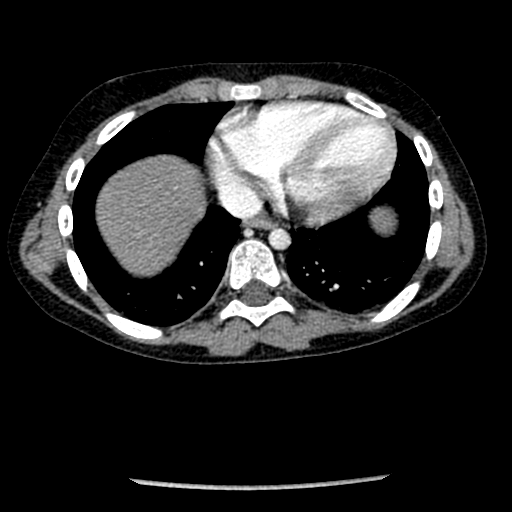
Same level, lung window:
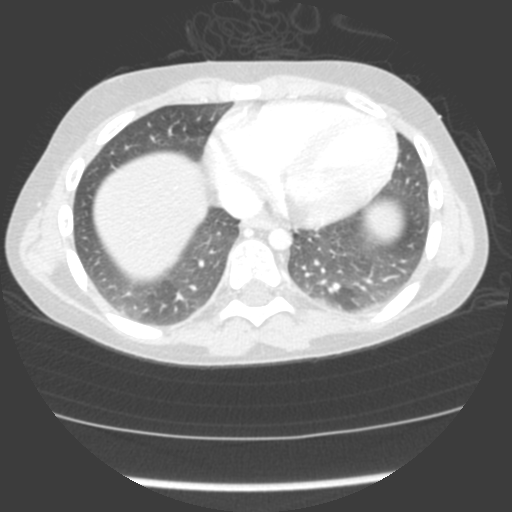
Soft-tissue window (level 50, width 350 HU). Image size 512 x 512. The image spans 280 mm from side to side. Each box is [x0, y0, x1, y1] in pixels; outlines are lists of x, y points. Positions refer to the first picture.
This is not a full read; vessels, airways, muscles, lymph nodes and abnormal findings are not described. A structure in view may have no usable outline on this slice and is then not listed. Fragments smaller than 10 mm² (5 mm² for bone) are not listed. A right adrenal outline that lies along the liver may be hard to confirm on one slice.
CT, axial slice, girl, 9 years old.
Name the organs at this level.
Spinal canal, right lung, left lung, heart, esophagus and liver.
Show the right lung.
Outline 225,102 230,106 213,126 198,160 177,151 146,153 115,167 95,192 95,231 105,252 130,287 166,276 181,258 210,207 221,208 238,221 239,232 227,252 223,272 208,298 179,321 160,324 143,321 135,305 126,307 110,302 84,268 74,243 76,189 86,167 104,145 135,120 163,106.
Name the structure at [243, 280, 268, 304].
Spinal canal.
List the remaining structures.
Left lung: outline 398,134 413,145 425,172 428,211 425,244 415,268 404,282 384,292 371,293 370,300 356,309 345,309 329,301 322,291 314,295 307,283 301,287 291,277 288,261 294,241 292,235 299,230 311,230 318,238 321,228 360,214 368,242 388,244 397,238 404,225 402,209 395,200 380,197 380,194 392,179 394,169 401,166 397,162 400,151 with a hole 370,273 374,282 371,286 362,279 with a hole 323,277 329,284 338,281 340,289 330,294 326,286 317,283 with a hole 354,281 364,284 368,290 363,292 353,285
Heart: outline 286,99 343,104 380,119 393,131 396,146 389,174 374,193 351,211 322,223 291,224 240,211 226,203 213,189 206,172 205,151 220,121 233,110 246,105
Esophagus: [242, 218, 273, 228]
Liver: outline 156,155 177,156 198,168 205,187 205,211 166,267 148,277 138,277 122,265 102,237 96,222 96,201 113,174; [369, 205, 397, 236]
Bones: [58, 205, 72, 235]; outline 78,159 81,159 83,161 83,169 77,184 73,189 69,190 65,182 66,175 70,166; outline 69,250 74,252 77,256 85,273 85,289 80,287 72,275 67,261 67,253; outline 129,112 132,112 133,115 125,125 103,143 97,142 98,136 107,124 117,117; outline 107,314 116,315 133,322 148,326 158,330 160,332 160,335 156,338 138,338 127,334 118,329 108,319; outline 277,297 280,297 286,301 291,306 292,310 277,311 266,317 259,325 256,325 247,317 241,315 229,315 224,318 220,316 222,311 234,300 237,300 249,307 260,307 267,305; [230, 240, 279, 288]; [231, 86, 259, 99]; outline 349,92 361,96 372,102 378,106 385,115 383,117 377,117 357,107 346,97; outline 415,283 418,285 415,294 396,314 386,320 373,321 373,319 405,288; outline 416,136 420,136 423,138 429,146 432,155 432,160 429,165 426,165 424,163 418,152 414,142 414,138; [426, 222, 441, 258]; [429, 180, 443, 208]
Skin surface: outline 208,62 347,62 382,70 413,89 441,121 465,164 481,207 486,255 481,273 468,295 452,310 431,321 363,347 280,361 217,365 176,363 136,355 93,339 44,312 16,278 8,258 6,241 22,190 59,125 85,94 107,80 143,70